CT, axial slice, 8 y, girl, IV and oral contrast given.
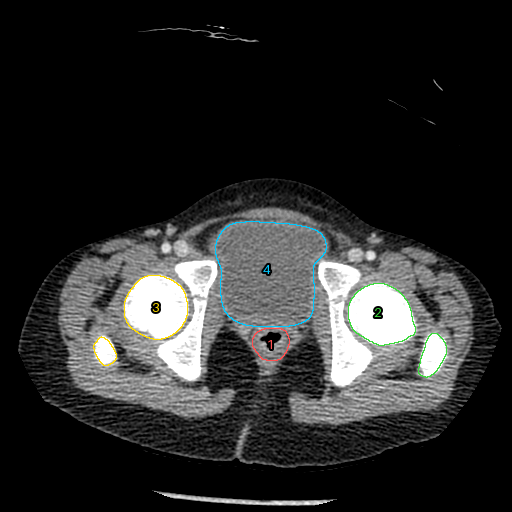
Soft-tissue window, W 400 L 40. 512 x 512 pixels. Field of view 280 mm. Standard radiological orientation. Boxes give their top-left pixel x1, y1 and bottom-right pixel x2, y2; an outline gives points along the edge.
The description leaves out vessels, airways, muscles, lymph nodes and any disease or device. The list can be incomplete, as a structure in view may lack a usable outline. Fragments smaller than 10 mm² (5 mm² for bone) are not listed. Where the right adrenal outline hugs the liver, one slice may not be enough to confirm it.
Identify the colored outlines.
1: rectum
2: head of the left femur
3: head of the right femur
4: bladder
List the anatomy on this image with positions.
Bladder: outline [245, 221, 306, 226, 324, 237, 325, 252, 313, 266, 313, 310, 305, 321, 289, 326, 252, 326, 233, 320, 224, 311, 220, 295, 221, 269, 215, 244, 226, 226]
Rectum: outline [264, 328, 281, 328, 286, 331, 289, 338, 289, 344, 286, 352, 280, 359, 262, 359, 253, 348, 252, 338, 254, 334, 257, 331]
Head of the right femur: outline [101, 336, 109, 341, 116, 353, 115, 360, 108, 365, 103, 365, 99, 361, 93, 348, 94, 343]; outline [147, 275, 160, 275, 169, 278, 180, 285, 185, 293, 187, 301, 185, 321, 175, 333, 165, 338, 153, 339, 138, 333, 128, 325, 124, 317, 124, 301, 128, 292, 140, 278]
Head of the left femur: outline [373, 283, 387, 284, 404, 296, 409, 304, 415, 326, 413, 335, 402, 341, 378, 345, 352, 329, 348, 319, 349, 302, 358, 290]; outline [431, 333, 437, 333, 443, 339, 446, 345, 446, 354, 437, 370, 430, 376, 425, 377, 418, 373, 418, 367, 425, 346, 425, 342]
Remaining bones: outline [194, 298, 205, 300, 206, 304, 200, 335, 201, 344, 199, 357, 201, 369, 199, 375, 195, 379, 188, 380, 168, 367, 168, 364, 158, 355, 158, 348, 165, 341, 175, 338, 191, 321, 194, 312]; outline [195, 260, 210, 260, 216, 264, 217, 273, 215, 279, 209, 287, 207, 295, 204, 297, 196, 293, 192, 294, 189, 286, 178, 275, 175, 270, 175, 267, 178, 264, 182, 262, 189, 262]; outline [323, 261, 335, 262, 349, 266, 357, 270, 359, 273, 358, 280, 347, 291, 345, 297, 340, 294, 330, 300, 335, 304, 343, 301, 344, 306, 342, 313, 344, 323, 352, 333, 353, 337, 365, 346, 371, 352, 372, 356, 367, 366, 361, 373, 345, 385, 335, 384, 330, 377, 330, 372, 332, 370, 332, 334, 330, 325, 331, 301, 328, 299, 328, 293, 318, 277, 318, 268]
Body surface (skin): outline [260, 178, 286, 179, 312, 186, 366, 222, 421, 242, 453, 258, 482, 283, 497, 318, 497, 337, 471, 393, 435, 436, 366, 459, 321, 467, 282, 468, 233, 461, 204, 461, 155, 451, 108, 435, 59, 410, 41, 394, 22, 358, 20, 335, 38, 288, 60, 260, 96, 240, 168, 218, 224, 186]